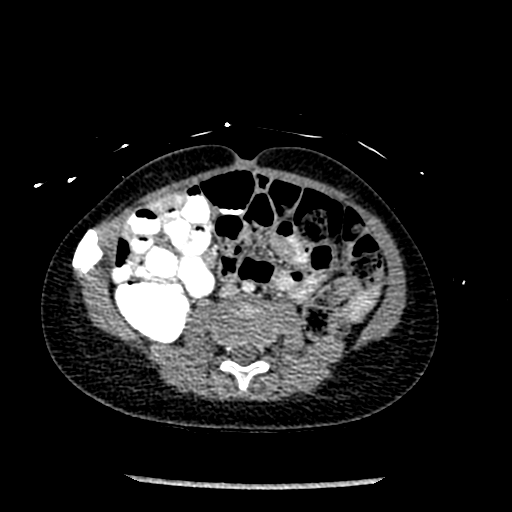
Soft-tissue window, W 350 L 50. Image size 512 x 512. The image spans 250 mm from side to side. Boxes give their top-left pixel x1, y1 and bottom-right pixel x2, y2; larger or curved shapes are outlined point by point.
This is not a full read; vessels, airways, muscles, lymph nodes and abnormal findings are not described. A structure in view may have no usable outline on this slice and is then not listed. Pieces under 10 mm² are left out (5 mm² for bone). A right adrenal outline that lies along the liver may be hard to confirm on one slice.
CT, axial slice, boy, younger than 2 years, IV and oral contrast given.
Anatomy:
Small intestine: outline [238, 167, 321, 190, 360, 213, 367, 229, 350, 242, 344, 272, 363, 292, 374, 290, 385, 278, 378, 302, 360, 324, 352, 325, 329, 305, 307, 301, 299, 306, 284, 292, 248, 280, 221, 282, 210, 296, 199, 297, 192, 304, 181, 333, 171, 343, 149, 339, 125, 321, 114, 303, 115, 286, 110, 276, 112, 239, 123, 217, 144, 201]; 71.3 cm²
Large intestine: x1=302 y1=304 x2=351 y2=343; x1=345 y1=231 x2=384 y2=291; 7.8 cm²
Bones: outline [227, 360, 232, 361, 243, 367, 258, 361, 263, 361, 269, 367, 264, 372, 254, 374, 250, 378, 246, 388, 242, 390, 239, 387, 236, 376, 230, 371, 225, 371, 220, 368, 221, 364]
Skin surface: outline [193, 144, 218, 144, 242, 156, 252, 156, 277, 146, 310, 148, 349, 168, 390, 207, 425, 262, 438, 311, 437, 338, 429, 363, 403, 396, 371, 416, 328, 429, 282, 433, 230, 432, 169, 427, 125, 415, 83, 393, 60, 371, 46, 346, 41, 323, 43, 283, 56, 249, 72, 227, 133, 170, 165, 152]